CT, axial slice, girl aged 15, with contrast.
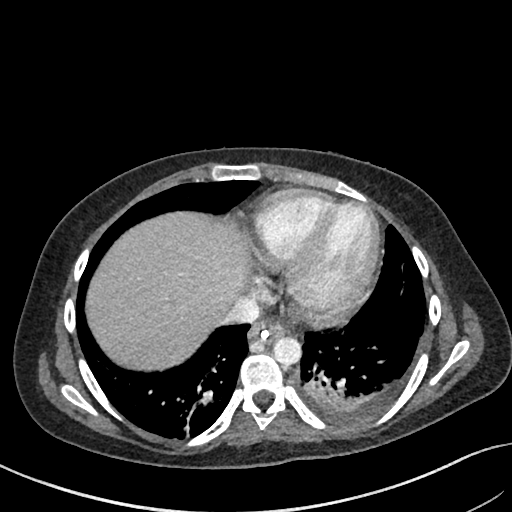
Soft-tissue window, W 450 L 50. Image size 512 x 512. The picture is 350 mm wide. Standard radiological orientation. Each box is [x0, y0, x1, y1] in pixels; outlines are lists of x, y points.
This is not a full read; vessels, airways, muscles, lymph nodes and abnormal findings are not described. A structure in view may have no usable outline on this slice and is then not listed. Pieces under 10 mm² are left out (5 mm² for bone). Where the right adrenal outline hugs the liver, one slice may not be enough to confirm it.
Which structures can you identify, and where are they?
[{"structure": "right lung", "location": ["outline 228,180 253,180 259,185 251,196 222,214 177,210 129,228 99,262 85,296 87,323 98,345 117,365 135,371 161,371 182,363 220,326 249,326 248,352 241,363 235,388 219,416 197,435 187,435 182,439 166,438 125,418 98,383 77,337 78,285 98,239 134,204 182,183"]},
{"structure": "liver", "location": ["outline 177,211 214,214 235,222 249,245 249,275 224,318 181,362 159,370 122,367 101,348 86,319 85,304 90,283 110,248 124,233 148,219"]},
{"structure": "heart", "location": ["outline 276,186 312,188 356,200 379,217 383,239 377,275 369,295 353,311 345,315 318,313 297,303 278,280 257,235 251,213 254,200"]},
{"structure": "spinal canal", "location": ["[252, 390, 274, 407]"]},
{"structure": "esophagus", "location": ["[253, 320, 286, 344]"]},
{"structure": "left lung", "location": ["outline 389,225 401,234 408,245 421,275 426,299 426,323 411,363 394,383 358,396 347,396 343,380 332,383 321,372 303,381 300,378 300,359 305,332 342,326 366,301 378,278 384,252 384,233"]},
{"structure": "bones", "location": ["outline 67,385 74,388 94,409 96,412 95,415 73,403 63,394 62,387", "[64, 299, 75, 331]", "outline 85,250 88,251 87,261 79,278 76,280 74,278 75,264 78,258", "outline 80,360 83,360 87,365 104,394 108,405 120,418 119,419 110,413 90,391 82,377 79,368", "outline 260,354 273,358 281,373 281,384 284,387 292,387 302,403 324,426 316,428 303,420 290,401 284,397 285,407 277,411 271,421 263,429 260,429 252,413 243,409 244,400 242,398 235,408 228,426 222,432 201,444 189,445 190,441 207,430 217,420 234,392 244,389 241,378 242,365 250,356 with a hole 262,388 275,394 274,402 267,410 273,415 268,418 255,415 259,409 254,405 251,397 254,392", "[212, 165, 258, 179]", "outline 338,182 341,182 352,190 362,195 365,200 364,201 337,191 336,188 338,186", "outline 424,354 427,357 427,364 424,374 417,387 395,413 386,420 378,423 384,415 395,405 408,384 418,361", "outline 414,247 416,247 422,253 427,262 428,271 426,276 422,274 416,263 412,252 412,249", "[429, 295, 440, 324]", "outline 462,341 467,341 469,343 465,353 451,364 434,384 431,384 430,380 446,364 454,347 459,342"]},
{"structure": "skin surface", "location": ["outline 249,147 336,152 385,168 422,189 448,219 510,322 510,375 485,397 390,443 339,457 300,459 265,467 179,469 144,465 93,453 48,433 32,418 20,397 13,357 16,332 32,278 55,227 91,192 137,166 184,152"]}]